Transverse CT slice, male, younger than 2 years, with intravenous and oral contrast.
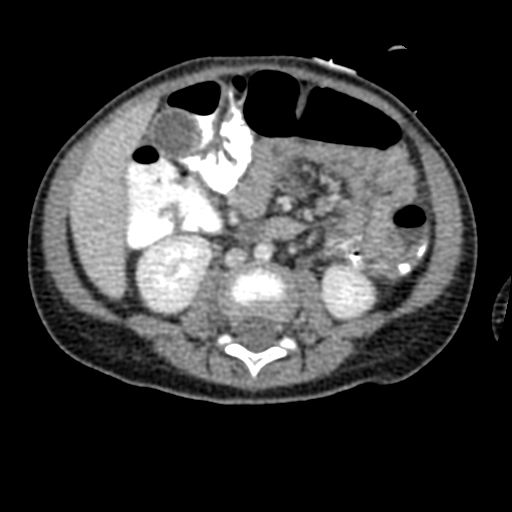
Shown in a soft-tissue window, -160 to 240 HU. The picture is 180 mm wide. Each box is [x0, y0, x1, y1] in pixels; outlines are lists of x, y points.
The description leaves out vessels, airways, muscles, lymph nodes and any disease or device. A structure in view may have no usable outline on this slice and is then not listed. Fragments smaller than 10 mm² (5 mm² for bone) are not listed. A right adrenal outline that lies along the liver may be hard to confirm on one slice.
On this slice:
- Liver: outline 156,97 159,101 155,111 125,161 125,292 120,299 112,300 91,283 76,252 68,219 70,192 80,163 96,135 119,115; area 11.2 cm²
- Large bowel: outline 259,67 282,69 371,102 403,126 405,137 399,145 385,150 301,138 259,138 255,141 249,165 235,184 222,196 209,191 223,217 221,233 176,232 140,249 130,248 126,243 126,167 132,151 140,143 149,142 165,158 183,166 180,158 191,156 201,140 201,128 196,117 187,111 167,108 164,105 165,95 174,88 195,81; [340, 244, 363, 268]; [396, 234, 429, 275]; area 29.0 cm²
- Right kidney: outline 185,233 196,234 209,240 211,254 208,265 187,307 172,315 153,313 146,309 138,295 135,282 136,264 143,253 156,242; area 5.9 cm²
- Gallbladder: [148, 109, 200, 158]; area 2.5 cm²
- Small bowel: outline 268,139 304,140 374,151 390,151 402,146 409,152 418,172 419,195 426,213 427,228 415,251 393,264 393,279 375,278 367,272 359,233 323,238 324,224 340,213 348,187 330,169 309,159 299,158 292,162 274,188 263,214 264,218 287,214 301,221 306,228 289,239 261,239 251,244 236,236 246,218 225,197 250,167 257,143; area 18.1 cm²
- Left kidney: outline 332,264 343,264 356,268 370,277 378,292 375,305 370,311 349,320 338,320 329,314 322,299 321,284 326,269; area 3.2 cm²
- Bone: outline 286,338 293,342 294,347 285,347 285,355 267,362 258,370 255,375 252,375 248,366 242,359 235,355 227,353 225,350 226,346 235,343 248,351 257,354 264,352 272,347 276,346 280,348 282,346 280,343; [232, 270, 283, 303]
- Body surface (skin): outline 212,56 301,57 357,74 409,110 453,162 467,191 476,228 474,291 467,312 453,336 435,357 413,374 391,383 359,387 304,401 219,404 137,386 106,375 70,356 47,331 32,297 27,268 31,211 47,168 69,137 123,90 172,66